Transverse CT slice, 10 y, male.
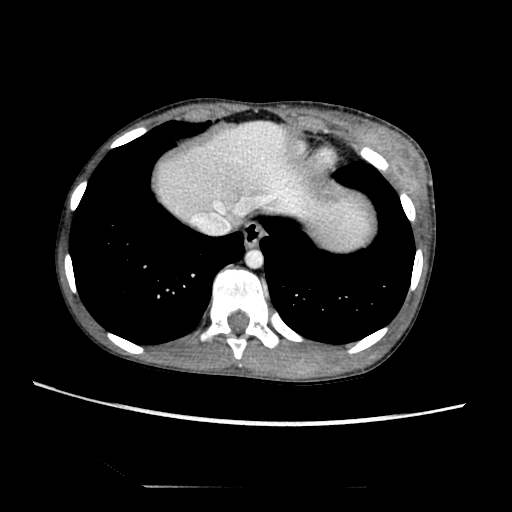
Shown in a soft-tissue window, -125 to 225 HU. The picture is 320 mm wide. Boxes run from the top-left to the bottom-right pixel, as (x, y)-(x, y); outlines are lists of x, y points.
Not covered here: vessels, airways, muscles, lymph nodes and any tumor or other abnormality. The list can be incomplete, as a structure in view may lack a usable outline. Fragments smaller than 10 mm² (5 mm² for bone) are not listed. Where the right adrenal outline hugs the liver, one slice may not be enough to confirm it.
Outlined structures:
Spinal canal at (227, 310)-(250, 330). Right lung: outline (173, 120) (204, 127) (197, 133) (173, 139) (173, 145) (154, 161) (148, 187) (155, 205) (182, 226) (204, 236) (219, 238) (239, 232) (243, 237) (243, 254) (215, 273) (209, 300) (190, 331) (160, 343) (137, 343) (107, 329) (84, 304) (76, 286) (70, 231) (88, 182) (108, 153). The left lung is at outline (356, 162) (373, 167) (397, 195) (411, 229) (415, 251) (405, 296) (389, 322) (358, 339) (329, 343) (299, 333) (282, 318) (270, 296) (260, 241) (270, 234) (264, 225) (265, 220) (277, 218) (291, 223) (314, 248) (322, 252) (349, 256) (368, 249) (380, 230) (376, 204) (365, 191) (336, 177) (340, 170). Heart: outline (300, 133) (304, 135) (311, 146) (328, 145) (337, 153) (337, 162) (329, 174) (321, 191) (305, 171) (296, 153) (295, 142). Esophagus at (242, 220)-(262, 248). The liver is at outline (258, 121) (275, 122) (287, 129) (297, 162) (324, 199) (329, 201) (348, 191) (357, 192) (367, 199) (376, 219) (375, 234) (370, 241) (349, 251) (331, 251) (320, 246) (303, 221) (294, 215) (257, 210) (232, 224) (216, 212) (197, 211) (184, 221) (164, 204) (154, 182) (156, 166) (162, 158) (206, 139) (224, 124). The bones are at (65, 256)-(75, 291); (70, 182)-(85, 209); outline (108, 334) (112, 334) (122, 338) (140, 347) (142, 351) (139, 353) (129, 352) (115, 344) (109, 338); outline (138, 128) (143, 128) (145, 131) (125, 143) (114, 147) (111, 146) (118, 138); outline (226, 270) (244, 270) (254, 275) (259, 281) (267, 308) (265, 325) (278, 340) (273, 347) (265, 345) (257, 336) (246, 333) (249, 316) (239, 307) (227, 315) (226, 320) (230, 329) (228, 333) (219, 332) (202, 338) (202, 335) (212, 325) (211, 311) (214, 299) (214, 283) (218, 275); (228, 338)-(245, 358); outline (274, 314) (277, 314) (281, 321) (293, 331) (301, 340) (294, 341) (288, 339) (280, 333) (275, 328) (272, 322) (272, 317); outline (384, 328) (386, 329) (386, 332) (370, 346) (357, 352) (351, 353) (349, 351) (357, 343) (367, 336); outline (365, 147) (379, 154) (386, 161) (387, 167) (385, 169) (380, 169) (363, 157) (361, 151); outline (402, 194) (405, 194) (414, 206) (415, 216) (412, 220) (408, 218) (402, 206) (400, 198); (411, 250)-(422, 289). The skin surface is at outline (193, 98) (244, 102) (310, 100) (338, 104) (393, 124) (421, 148) (433, 182) (433, 263) (411, 328) (377, 367) (352, 379) (316, 385) (283, 385) (169, 373) (114, 357) (91, 340) (76, 322) (62, 295) (55, 261) (62, 215) (72, 186) (125, 126) (154, 110).